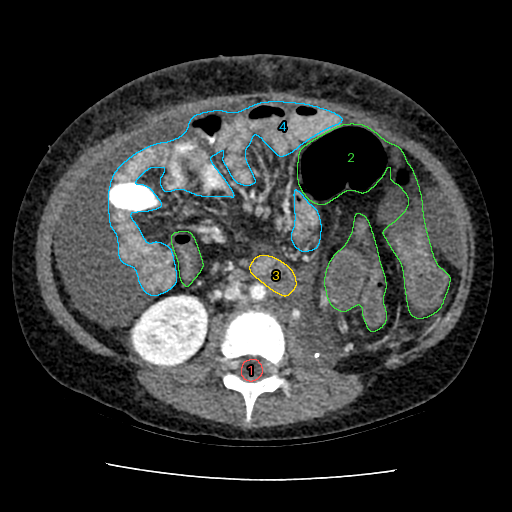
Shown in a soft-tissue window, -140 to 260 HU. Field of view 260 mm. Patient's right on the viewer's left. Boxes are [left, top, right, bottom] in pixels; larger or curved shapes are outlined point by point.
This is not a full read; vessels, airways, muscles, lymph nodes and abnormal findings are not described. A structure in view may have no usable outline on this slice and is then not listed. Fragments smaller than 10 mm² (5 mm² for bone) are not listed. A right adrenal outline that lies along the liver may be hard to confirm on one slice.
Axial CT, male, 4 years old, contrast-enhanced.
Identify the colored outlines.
1: spinal canal
2: large intestine
3: duodenum
4: small intestine
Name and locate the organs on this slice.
Small intestine: outline 268,101 317,106 334,112 342,120 283,156 277,155 255,134 245,150 246,161 255,179 250,185 237,183 232,178 222,160 222,150 213,155 210,159 231,188 233,197 201,196 183,189 164,191 160,185 164,168 146,170 135,182 149,187 161,206 130,215 147,242 161,242 171,249 176,270 176,282 170,289 158,295 146,293 134,268 120,260 117,237 110,226 108,190 114,172 136,152 180,136 196,114 213,110 237,112; [291, 189, 321, 251]; 42.6 cm²
Right kidney: outline 175,294 192,296 204,305 207,327 203,343 190,358 181,363 174,365 150,363 132,346 130,331 149,307 162,298; 11.0 cm²
Large intestine: [171, 231, 203, 286]; outline 350,123 367,126 398,146 417,180 433,256 450,277 441,307 427,317 416,318 410,314 401,264 382,233 408,204 406,194 390,179 390,168 368,191 347,190 325,204 309,200 298,184 300,149 325,132; outline 356,213 364,215 369,222 386,282 383,296 386,320 382,327 375,331 367,328 362,308 358,304 346,311 334,308 327,298 324,286 328,263 347,241; 43.2 cm²
Spinal canal: [241, 359, 262, 381]
Duodenum: [249, 255, 296, 296]; 3.3 cm²
Bones: [222, 311, 284, 364]; outline 228,374 234,375 242,381 248,383 255,383 274,375 279,379 283,380 283,383 273,391 262,392 256,397 248,419 245,400 242,393 237,390 228,388 224,384 223,379
Skin surface: outline 248,54 322,60 357,70 392,86 420,105 443,127 477,180 487,209 493,244 493,272 485,316 459,373 442,392 418,407 355,429 305,439 235,441 184,435 140,423 63,386 39,363 24,337 12,284 14,231 26,189 52,143 90,106 140,76 201,58